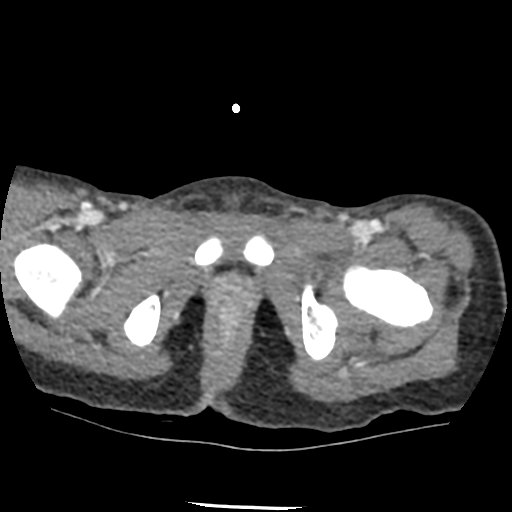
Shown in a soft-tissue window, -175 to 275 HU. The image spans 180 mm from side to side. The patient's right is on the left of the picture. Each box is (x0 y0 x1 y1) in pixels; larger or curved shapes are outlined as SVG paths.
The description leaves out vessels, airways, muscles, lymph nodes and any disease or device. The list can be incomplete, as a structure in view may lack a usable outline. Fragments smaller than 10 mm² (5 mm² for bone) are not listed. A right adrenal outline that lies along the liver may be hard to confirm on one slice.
CT, axial slice, girl, younger than 2 years, contrast-enhanced.
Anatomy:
Right proximal femur: outline M41 245H48L62 252L76 266L80 274L76 286L58 316L49 314L31 299L15 271L17 256L27 249Z
Rectum: (216 301 241 330)
Left proximal femur: outline M352 264L368 270H392L406 276L425 291L432 309L429 317L413 325L402 327L352 305L344 288V276Z
Other bones: (124 295 160 346); (194 237 222 265); (243 236 274 266); (301 285 337 360)
Skin surface: outline M31 169L56 172L102 188L133 194L165 192L206 178L240 176L292 194L338 204H360L404 193L450 198L473 209L490 227L510 280V306L472 389L457 406L438 414H395L354 429L324 432L263 428L212 414L166 416L107 410L78 403L55 395L38 384L1 311V305H4L0 282V229L4 209L1 201L16 177Z